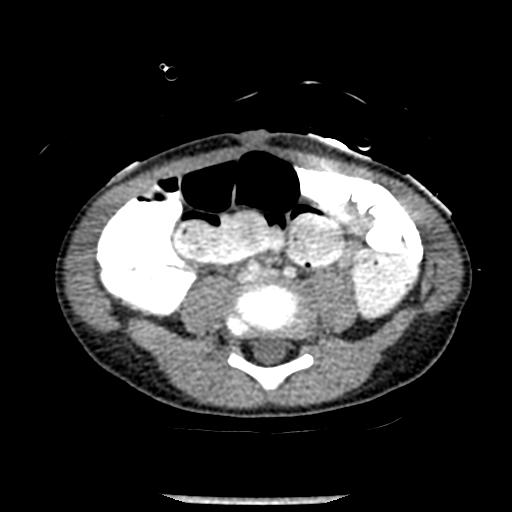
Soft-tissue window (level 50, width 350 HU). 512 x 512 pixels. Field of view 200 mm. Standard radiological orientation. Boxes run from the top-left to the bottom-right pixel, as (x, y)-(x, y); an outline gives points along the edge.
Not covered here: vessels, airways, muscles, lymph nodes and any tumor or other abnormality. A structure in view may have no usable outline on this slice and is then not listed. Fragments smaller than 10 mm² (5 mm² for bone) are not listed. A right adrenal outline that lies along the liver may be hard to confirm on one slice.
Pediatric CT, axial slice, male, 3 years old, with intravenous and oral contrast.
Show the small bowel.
Outline (296, 165) (360, 176) (384, 186) (415, 224) (422, 242) (422, 262) (417, 263) (402, 253) (362, 247) (351, 256) (348, 269) (338, 268) (348, 246) (344, 228) (333, 215) (303, 196).
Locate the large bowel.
Outline (248, 148) (268, 150) (293, 164) (299, 176) (302, 197) (336, 220) (343, 230) (346, 247) (339, 260) (332, 266) (304, 269) (282, 253) (264, 251) (219, 267) (189, 263) (197, 275) (195, 280) (175, 311) (167, 317) (143, 313) (113, 296) (102, 283) (96, 261) (98, 240) (113, 215) (159, 178) (178, 175) (186, 168) (221, 160); outline (361, 249) (400, 254) (417, 264) (420, 270) (419, 278) (412, 289) (390, 311) (371, 321) (366, 321) (359, 315) (352, 284) (351, 261).
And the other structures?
- Bone: (228, 285)-(296, 334); outline (233, 353) (247, 362) (262, 368) (272, 368) (289, 363) (304, 354) (309, 354) (312, 357) (313, 362) (305, 368) (296, 370) (288, 374) (274, 388) (266, 389) (255, 377) (237, 367) (232, 366) (228, 362) (230, 355)
- Body surface (skin): outline (242, 131) (313, 134) (336, 140) (412, 177) (447, 208) (468, 253) (471, 283) (449, 343) (420, 376) (370, 401) (318, 415) (276, 419) (224, 418) (183, 411) (141, 393) (99, 366) (77, 341) (58, 303) (55, 267) (62, 240) (80, 208) (113, 176) (139, 160) (191, 140)